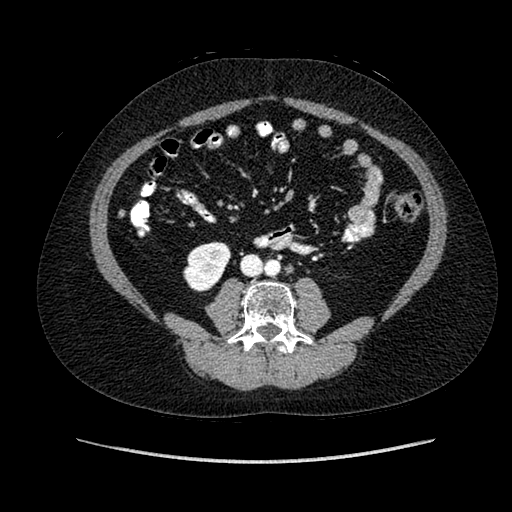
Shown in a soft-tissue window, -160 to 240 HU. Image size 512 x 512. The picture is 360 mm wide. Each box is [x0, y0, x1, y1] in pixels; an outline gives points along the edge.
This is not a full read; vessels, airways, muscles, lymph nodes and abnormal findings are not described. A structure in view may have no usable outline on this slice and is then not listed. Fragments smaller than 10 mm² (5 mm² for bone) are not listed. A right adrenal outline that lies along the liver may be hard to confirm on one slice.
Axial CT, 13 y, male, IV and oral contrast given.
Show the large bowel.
At [116, 209, 126, 218]; [392, 189, 425, 225]; area 5.0 cm².
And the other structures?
- Small bowel: outline 231,125 239,126 239,136 236,138 225,136 211,153 208,152 205,146 196,149 180,147 177,150 171,158 167,174 161,179 156,191 148,200 153,232 143,239 138,239 131,223 131,215 135,204 142,199 142,187 146,183 144,170 150,164 152,157 161,153 157,143 169,136 181,136 189,140 202,127 213,127 218,132 222,132; outline 180,190 184,190 194,195 211,213 215,220 213,222 206,220 188,204 185,203 179,196; outline 287,220 295,220 296,222 298,229 294,238 298,242 303,244 317,244 321,247 321,250 315,253 303,255 290,248 282,250 273,250 268,247 264,249 258,249 249,242 249,240 253,237 265,234 274,229 279,229; outline 260,119 271,120 273,122 274,127 277,130 285,132 289,135 291,143 291,150 289,153 278,153 272,147 269,137 260,137 257,135 253,128 253,125 257,120; [291, 118, 303, 130]; [319, 124, 334, 138]; [342, 137, 357, 154]; outline 366,154 374,160 383,174 383,185 377,200 373,204 375,227 370,234 344,241 342,237 348,233 344,225 344,219 353,205 364,200 364,170 359,159; area 37.5 cm²
- Right kidney: [183, 242, 230, 291]; area 8.3 cm²
- Bone: outline 266,282 282,284 288,289 291,298 295,302 292,312 293,326 298,332 307,336 311,340 310,343 299,339 290,352 286,349 281,350 282,346 286,347 285,344 274,338 282,329 272,321 257,326 256,331 263,340 255,342 247,350 240,339 232,342 228,341 244,326 244,305 242,302 248,288 253,284
- Body surface (skin): outline 244,57 325,60 379,80 419,115 461,173 479,209 493,249 497,303 489,334 478,354 439,389 397,407 360,415 310,417 262,413 186,419 126,405 95,391 75,377 52,350 38,314 38,265 58,203 87,149 117,113 162,78 201,60